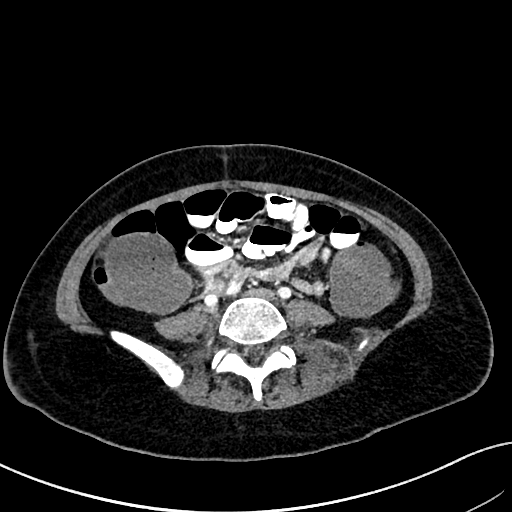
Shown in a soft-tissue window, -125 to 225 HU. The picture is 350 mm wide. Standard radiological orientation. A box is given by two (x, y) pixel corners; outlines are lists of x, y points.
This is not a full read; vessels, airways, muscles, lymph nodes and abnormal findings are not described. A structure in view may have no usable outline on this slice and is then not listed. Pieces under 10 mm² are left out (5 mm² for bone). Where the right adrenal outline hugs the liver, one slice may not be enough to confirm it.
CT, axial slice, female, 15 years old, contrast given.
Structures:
Small intestine: outline (207, 188) (278, 193) (301, 202) (328, 204) (358, 218) (362, 234) (351, 245) (334, 249) (326, 263) (316, 258) (294, 270) (294, 277) (312, 284) (317, 280) (323, 282) (325, 291) (319, 297) (303, 293) (284, 281) (264, 282) (248, 277) (231, 298) (223, 299) (215, 293) (208, 293) (190, 302) (188, 300) (203, 289) (204, 281) (184, 255) (198, 229) (189, 221) (183, 199); about 64.4 cm² on this slice
Large intestine: outline (172, 199) (181, 200) (188, 222) (197, 231) (181, 253) (171, 249) (178, 266) (192, 280) (186, 299) (166, 315) (112, 302) (92, 279) (92, 262) (98, 246) (125, 215); outline (359, 241) (372, 244) (383, 254) (399, 274) (401, 289) (389, 305) (373, 315) (345, 317) (335, 313) (330, 304) (330, 265) (339, 250); about 60.6 cm² on this slice
Skeleton: outline (112, 332) (119, 332) (131, 336) (155, 348) (169, 358) (182, 371) (183, 376) (179, 384) (176, 386) (171, 386) (166, 383) (153, 366) (130, 349) (117, 342) (113, 338); outline (282, 346) (287, 346) (293, 351) (295, 363) (289, 367) (280, 367) (272, 370) (261, 381) (261, 397) (258, 400) (255, 398) (250, 381) (246, 377) (233, 371) (217, 371) (214, 367) (212, 367) (214, 356) (219, 351) (224, 350) (225, 356) (233, 353) (237, 355) (247, 366) (251, 368) (260, 368) (274, 352) (280, 351); outline (242, 298) (260, 298) (270, 303) (283, 318) (286, 325) (285, 329) (266, 341) (256, 343) (241, 343) (221, 334) (219, 327) (227, 308) (233, 302)
Outer skin contour: outline (206, 144) (272, 144) (323, 156) (373, 178) (421, 211) (450, 245) (487, 314) (493, 339) (493, 359) (483, 384) (465, 399) (359, 441) (308, 455) (257, 461) (192, 461) (128, 451) (66, 427) (21, 402) (1, 374) (1, 343) (24, 279) (46, 244) (93, 192) (119, 173) (152, 156)